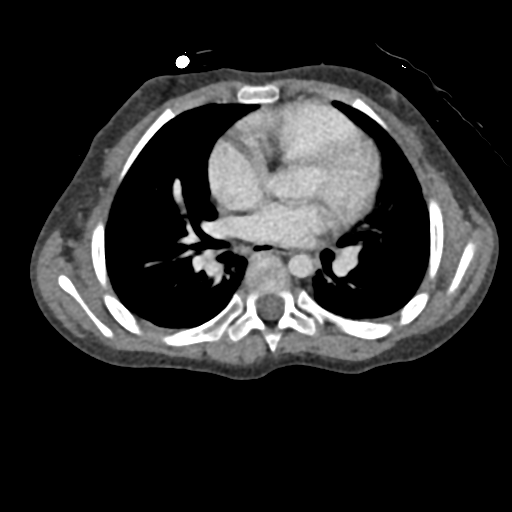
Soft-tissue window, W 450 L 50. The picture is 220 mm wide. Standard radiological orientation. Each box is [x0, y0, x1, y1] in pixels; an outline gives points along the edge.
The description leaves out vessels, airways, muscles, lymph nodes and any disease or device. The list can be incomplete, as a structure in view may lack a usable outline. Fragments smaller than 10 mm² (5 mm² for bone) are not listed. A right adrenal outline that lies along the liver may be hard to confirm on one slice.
Axial CT image, 4 y, female, with contrast.
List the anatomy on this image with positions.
Right lung: outline 208,104 243,104 251,109 215,141 207,159 209,198 215,208 215,218 200,222 201,238 185,217 186,233 179,241 187,245 199,244 197,249 190,249 186,254 193,270 204,272 215,283 225,274 225,265 218,259 225,251 243,257 246,264 238,286 219,312 198,325 165,327 130,310 115,292 106,266 106,226 120,185 150,139 176,116 with a hole 176,178 181,185 186,209 184,215 173,199 172,185; about 35.8 cm² on this slice
Heart: outline 285,101 314,101 330,106 364,133 377,151 379,177 372,207 326,246 293,247 253,241 228,236 221,226 209,175 214,148 224,134 245,116; about 36.9 cm² on this slice
Esophagus: [251, 243, 291, 255]
Spinal canal: [257, 295, 283, 319]
Left lung: outline 341,105 364,114 389,137 409,165 427,211 429,250 423,274 402,305 381,315 344,315 326,308 316,298 314,280 317,277 337,291 341,291 344,285 351,290 350,294 356,290 366,291 348,277 360,264 368,234 376,234 379,244 384,242 386,230 377,225 376,216 394,193 386,189 388,164 383,145 343,111 with a hole 391,201 396,203 396,209 384,216 381,212; about 17.4 cm² on this slice
Nipple region of the left breast: [384, 88, 398, 99]
Skeleton: outline 61,275 65,276 72,283 75,290 87,308 101,323 110,330 112,334 110,336 106,336 96,325 81,304 71,294 60,286 58,283 58,278; [91, 225, 105, 284]; outline 106,295 114,298 130,313 139,330 139,333 135,333 125,328 112,315 105,302 104,297; outline 167,109 169,109 174,115 164,122 147,140 122,175 124,166 134,148 149,128; outline 235,295 237,295 240,299 241,310 227,324 225,329 217,339 184,345 172,345 164,340 164,338 166,337 198,327 213,319 227,307; outline 252,294 256,295 254,300 255,312 264,327 263,329 253,327 240,338 233,340 230,337 228,330 247,311 247,300 249,296; [236, 86, 277, 102]; [266, 334, 279, 350]; outline 281,292 289,293 293,299 294,307 300,313 313,321 315,330 313,333 305,334 299,332 291,326 283,328 280,328 278,326 278,323 284,314 285,309 285,300 280,294; outline 301,292 304,292 320,308 334,316 337,316 345,320 369,322 373,324 385,324 390,327 390,330 380,337 369,339 346,332 335,321 326,316 323,316 320,322 310,311 299,305 298,298; outline 357,99 362,101 381,120 383,124 361,109 355,107 353,103; [401, 294, 427, 323]; [430, 202, 443, 276]; outline 470,243 473,245 473,253 471,259 459,283 452,291 450,291 450,286 456,274 464,250
Outer skin contour: outline 312,64 359,70 402,94 431,125 483,201 497,234 497,261 483,300 465,324 432,351 407,361 353,373 293,366 249,379 186,369 116,365 85,353 59,333 42,312 34,295 30,279 32,253 48,215 92,141 116,111 143,84 165,74 199,74 216,68 278,71